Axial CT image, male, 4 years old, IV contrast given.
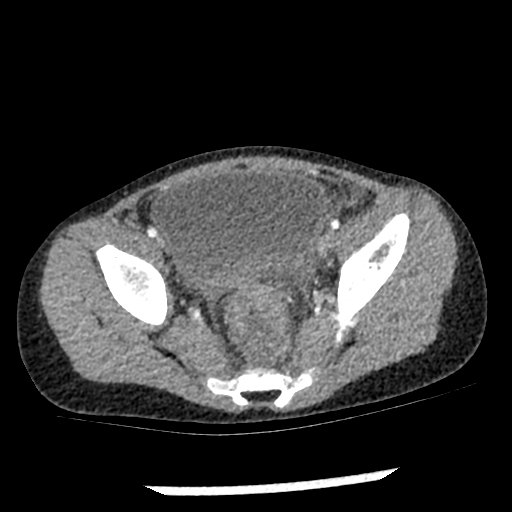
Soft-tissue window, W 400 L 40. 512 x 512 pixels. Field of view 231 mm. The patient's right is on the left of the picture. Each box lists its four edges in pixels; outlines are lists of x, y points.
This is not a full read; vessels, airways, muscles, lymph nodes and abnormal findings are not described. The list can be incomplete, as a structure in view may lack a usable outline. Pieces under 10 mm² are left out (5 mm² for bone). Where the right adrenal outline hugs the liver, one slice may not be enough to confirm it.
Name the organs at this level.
Large intestine, urinary bladder and rectum.
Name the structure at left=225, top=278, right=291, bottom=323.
Large intestine.
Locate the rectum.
Outline (261, 310) (282, 312) (288, 316) (290, 321) (291, 343) (289, 349) (286, 355) (275, 363) (257, 363) (247, 359) (231, 344) (227, 336) (228, 328) (236, 320) (246, 314).
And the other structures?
- Urinary bladder: outline (256, 170) (300, 174) (323, 189) (326, 215) (311, 252) (300, 259) (243, 267) (212, 285) (201, 286) (191, 282) (183, 274) (156, 226) (156, 201) (164, 193) (199, 178)
- Skeleton: outline (107, 244) (147, 262) (159, 273) (165, 286) (167, 304) (166, 314) (161, 323) (150, 324) (142, 321) (115, 299) (106, 283) (96, 254); outline (252, 371) (259, 372) (257, 375) (259, 377) (264, 373) (269, 372) (271, 374) (288, 376) (294, 380) (297, 380) (302, 374) (308, 373) (311, 378) (311, 383) (295, 392) (289, 401) (281, 407) (274, 403) (282, 392) (278, 388) (261, 390) (248, 389) (241, 391) (239, 394) (247, 403) (240, 405) (237, 404) (230, 395) (214, 393) (207, 384) (210, 378) (222, 382) (229, 382); outline (402, 213) (407, 216) (409, 222) (404, 251) (399, 261) (372, 297) (352, 316) (351, 320) (354, 323) (346, 325) (341, 330) (338, 340) (340, 326) (335, 316) (339, 313) (337, 292) (343, 264) (370, 242) (390, 220)
- Outer skin contour: outline (240, 146) (285, 146) (330, 154) (411, 178) (445, 199) (469, 231) (485, 279) (486, 320) (475, 351) (455, 372) (417, 391) (370, 405) (299, 419) (246, 425) (200, 425) (86, 415) (54, 404) (32, 378) (17, 337) (18, 293) (25, 269) (36, 250) (71, 214) (129, 182) (189, 156)